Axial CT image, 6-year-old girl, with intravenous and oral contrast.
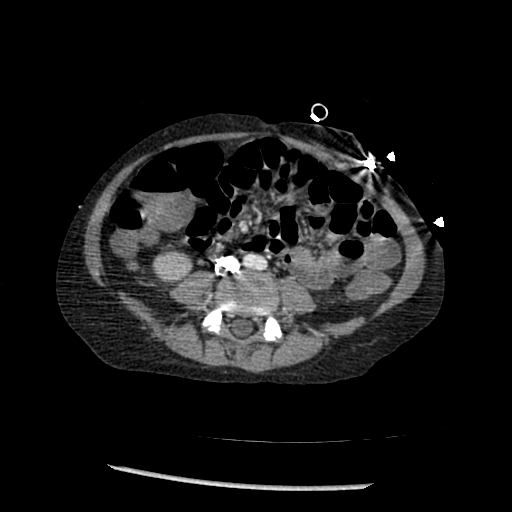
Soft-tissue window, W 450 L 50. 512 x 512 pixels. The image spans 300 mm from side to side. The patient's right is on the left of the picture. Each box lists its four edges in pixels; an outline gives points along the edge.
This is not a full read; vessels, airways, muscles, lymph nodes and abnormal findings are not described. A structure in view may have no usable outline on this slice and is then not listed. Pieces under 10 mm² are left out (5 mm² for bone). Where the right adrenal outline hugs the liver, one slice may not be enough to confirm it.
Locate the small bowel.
Outline (265, 136) (279, 138) (300, 148) (359, 184) (375, 206) (387, 211) (396, 222) (399, 233) (394, 238) (401, 260) (386, 268) (357, 267) (344, 278) (324, 287) (311, 288) (302, 284) (272, 255) (236, 251) (241, 241) (266, 227) (268, 218) (277, 213) (277, 205) (285, 203) (298, 206) (301, 247) (307, 246) (318, 258) (331, 246) (323, 229) (315, 233) (309, 229) (306, 214) (312, 210) (305, 194) (294, 187) (281, 194) (265, 194) (259, 187) (250, 189) (242, 213) (228, 232) (216, 236) (212, 247) (203, 253) (191, 249) (184, 239) (184, 230) (208, 199) (230, 155) (241, 144).
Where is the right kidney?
Outline (170, 251) (180, 252) (184, 254) (189, 260) (189, 269) (186, 274) (181, 278) (175, 280) (167, 280) (162, 278) (154, 269) (154, 261) (156, 258) (159, 255).
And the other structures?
Large bowel: outline (210, 140) (222, 149) (224, 162) (205, 199) (182, 228) (162, 231) (151, 245) (138, 243) (136, 257) (141, 268) (128, 268) (109, 246) (113, 230) (110, 219) (112, 204) (131, 189) (139, 168) (148, 160) (160, 157) (170, 147); outline (359, 270) (376, 270) (382, 272) (387, 275) (391, 279) (391, 281) (384, 291) (358, 301) (352, 302) (346, 297) (344, 293) (344, 287) (354, 276) (355, 273)
Bone: outline (229, 302) (232, 302) (235, 305) (229, 310) (223, 309) (221, 311) (221, 322) (219, 325) (218, 332) (211, 331) (208, 329) (208, 326) (203, 325) (203, 322) (209, 313) (219, 308) (222, 304) (226, 304); outline (270, 317) (277, 322) (281, 332) (281, 335) (273, 340) (267, 340) (263, 335) (265, 331) (265, 324) (268, 318)
Body surface (skin): outline (221, 112) (245, 114) (267, 122) (317, 120) (348, 132) (368, 152) (365, 165) (386, 171) (432, 228) (441, 249) (445, 272) (441, 304) (435, 316) (418, 333) (364, 373) (329, 383) (286, 385) (220, 383) (129, 371) (103, 361) (64, 318) (56, 294) (58, 259) (70, 223) (98, 179) (147, 136) (188, 118)